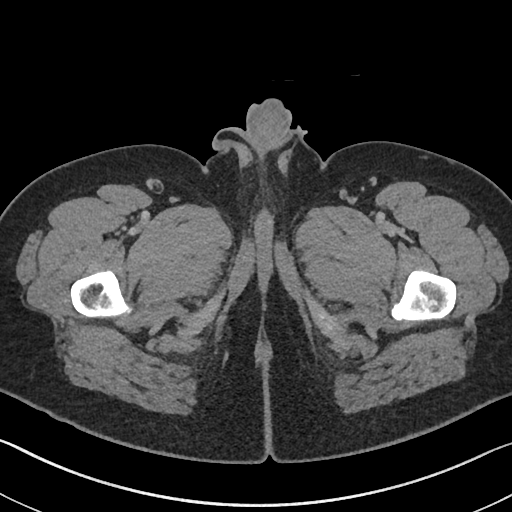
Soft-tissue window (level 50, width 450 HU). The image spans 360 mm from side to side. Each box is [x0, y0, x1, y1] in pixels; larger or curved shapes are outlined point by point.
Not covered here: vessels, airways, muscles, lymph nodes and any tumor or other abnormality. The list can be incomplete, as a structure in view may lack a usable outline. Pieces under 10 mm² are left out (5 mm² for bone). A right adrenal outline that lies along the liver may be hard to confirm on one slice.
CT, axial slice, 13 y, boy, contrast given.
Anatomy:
Right proximal femur at [70, 270, 130, 317]; 10.8 cm². The gonad (testis) is at [212, 138, 231, 150]. Left proximal femur at outline 417,269 447,277 455,283 456,302 451,312 444,318 421,320 397,320 393,318 391,314 392,307 400,299 409,273; 12.8 cm². The skin surface is at outline 265,100 280,102 310,146 322,155 363,142 406,144 465,164 510,195 511,396 428,435 362,455 315,463 268,460 254,465 216,465 170,459 120,447 1,394 1,210 46,172 104,150 155,144 204,159 211,153 210,142 219,132 242,124 250,109.